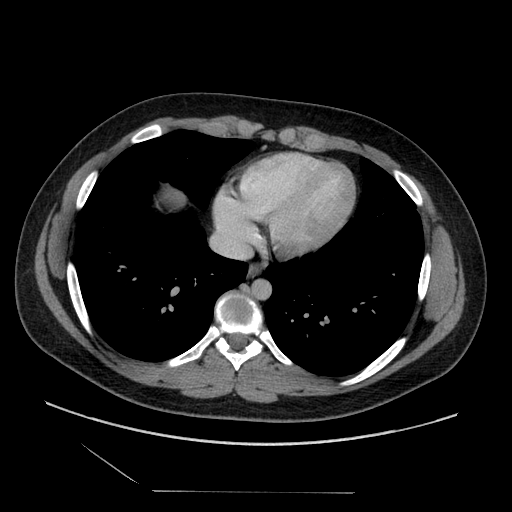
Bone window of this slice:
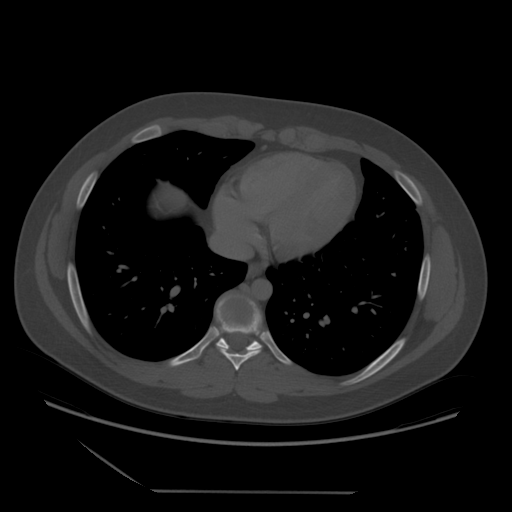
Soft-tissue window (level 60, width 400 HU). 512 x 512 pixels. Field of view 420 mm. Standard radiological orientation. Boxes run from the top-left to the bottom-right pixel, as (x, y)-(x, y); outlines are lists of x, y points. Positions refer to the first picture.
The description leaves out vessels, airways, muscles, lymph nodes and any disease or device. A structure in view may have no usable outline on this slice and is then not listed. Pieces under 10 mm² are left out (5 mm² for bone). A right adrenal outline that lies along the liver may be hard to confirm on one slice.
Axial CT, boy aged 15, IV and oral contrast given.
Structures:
Right lung: outline (177, 130) (190, 130) (214, 138) (250, 140) (254, 144) (217, 180) (205, 208) (199, 207) (183, 189) (161, 179) (156, 180) (147, 201) (147, 208) (154, 218) (190, 214) (202, 228) (207, 246) (224, 258) (244, 262) (247, 271) (240, 283) (215, 300) (209, 326) (198, 341) (172, 357) (146, 361) (121, 353) (96, 330) (86, 308) (76, 270) (76, 231) (80, 213) (104, 169) (135, 144) with a hole (121, 263) (128, 267) (117, 272) (117, 267) with a hole (175, 285) (180, 287) (180, 292) (170, 298) (169, 291) with a hole (166, 303) (171, 303) (174, 310) (160, 315) (159, 309); 177.3 cm²
Heart: outline (286, 150) (334, 160) (350, 168) (356, 202) (345, 225) (319, 248) (291, 259) (243, 260) (215, 252) (209, 246) (208, 238) (212, 231) (212, 203) (221, 183) (250, 160); 87.2 cm²
Spinal canal: outline (235, 332) (241, 332) (247, 337) (247, 344) (241, 348) (234, 348) (228, 342) (229, 336)
Esophagus: (248, 264)-(260, 277)
Left lung: outline (363, 158) (386, 172) (399, 185) (419, 215) (423, 255) (415, 300) (405, 326) (384, 351) (352, 373) (322, 375) (293, 361) (276, 344) (266, 322) (266, 305) (273, 291) (266, 270) (270, 266) (299, 261) (306, 255) (315, 254) (354, 218) (364, 186) (360, 168) with a hole (305, 311) (310, 314) (308, 318) (303, 316) with a hole (326, 314) (330, 322) (322, 327) (317, 321); 137.0 cm²
Bones: outline (69, 265) (72, 266) (77, 279) (79, 292) (81, 295) (81, 299) (87, 318) (88, 330) (82, 323) (72, 301) (67, 277) (67, 270); outline (92, 173) (95, 177) (93, 185) (83, 204) (81, 206) (78, 206) (77, 199) (79, 191) (86, 178); outline (153, 125) (157, 125) (159, 127) (160, 133) (158, 135) (133, 143) (130, 140) (134, 134); outline (212, 327) (215, 327) (219, 331) (219, 334) (202, 350) (198, 357) (175, 366) (170, 365) (171, 360) (183, 354) (197, 344); outline (224, 298) (225, 300) (221, 305) (220, 312) (222, 318) (227, 323) (231, 323) (234, 321) (232, 307) (235, 304) (238, 304) (241, 306) (242, 310) (245, 313) (245, 323) (248, 324) (251, 321) (254, 312) (250, 301) (254, 303) (260, 315) (260, 323) (257, 328) (259, 332) (257, 334) (252, 331) (248, 333) (243, 333) (240, 331) (228, 332) (221, 329) (222, 324) (217, 317) (216, 308) (218, 303); outline (221, 337) (229, 346) (226, 350) (229, 353) (244, 354) (246, 352) (246, 347) (254, 340) (261, 345) (261, 348) (258, 353) (242, 362) (236, 369) (216, 345) (216, 343); outline (266, 331) (269, 333) (277, 349) (290, 361) (290, 363) (286, 364) (279, 360) (267, 344) (261, 339) (261, 333); outline (402, 339) (404, 340) (404, 342) (399, 351) (380, 369) (359, 381) (353, 383) (344, 383) (358, 376) (391, 346); outline (395, 170) (399, 171) (413, 182) (421, 196) (421, 203) (418, 204) (399, 183) (394, 175); outline (426, 256) (429, 257) (430, 272) (425, 294) (422, 298) (420, 298) (418, 292) (418, 284) (420, 280) (422, 265)
Skin surface: outline (181, 92) (239, 94) (356, 112) (393, 128) (431, 157) (450, 180) (471, 216) (483, 250) (487, 278) (485, 302) (477, 330) (462, 357) (450, 370) (404, 397) (359, 415) (320, 423) (271, 425) (195, 419) (133, 405) (73, 373) (34, 343) (18, 314) (14, 270) (22, 227) (36, 194) (58, 163) (99, 124) (144, 100)